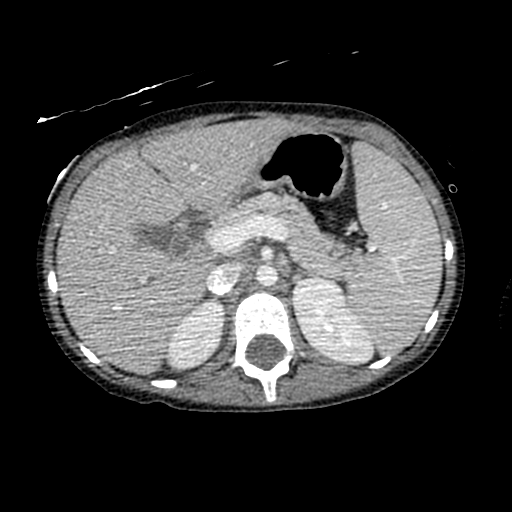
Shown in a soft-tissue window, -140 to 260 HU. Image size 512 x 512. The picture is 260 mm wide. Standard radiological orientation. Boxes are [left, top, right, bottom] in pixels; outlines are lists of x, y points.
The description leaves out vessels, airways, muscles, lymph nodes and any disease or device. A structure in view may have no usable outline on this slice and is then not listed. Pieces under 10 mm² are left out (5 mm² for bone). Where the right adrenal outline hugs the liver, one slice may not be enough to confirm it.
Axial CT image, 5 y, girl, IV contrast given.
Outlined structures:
Liver: outline 258,119 284,120 301,127 280,137 265,153 248,181 225,202 213,208 183,211 164,223 143,224 137,229 141,239 158,252 177,258 204,255 213,262 199,298 169,330 159,364 150,371 138,372 104,358 82,339 73,326 58,280 59,240 75,193 96,167 134,145 189,130
Gallbladder: outline 193,211 200,212 208,224 200,236 197,248 190,254 177,255 166,252 148,242 140,231 143,226 155,226 168,227 177,232 185,232 190,226 190,223 186,218 186,214
Right kidney: outline 210,298 218,300 223,309 223,325 219,343 213,353 201,364 187,370 175,369 166,360 166,351 172,332 181,320 200,303
Pancreas: outline 261,194 282,194 297,200 305,207 323,235 349,250 369,255 371,263 360,276 350,281 324,277 303,266 294,248 288,226 278,215 262,212 229,221 220,219 221,214 228,208
Spinal canal: outline 259,337 272,338 279,344 281,348 281,355 279,359 272,365 259,366 255,364 249,357 249,345 253,340
Stomach: outline 302,132 324,132 338,138 346,146 343,182 337,195 330,200 316,200 286,190 262,188 253,182 255,173 276,144 288,136
Left kidney: outline 304,278 322,278 339,286 350,312 372,342 374,352 370,360 361,365 342,363 324,355 306,339 296,319 292,301 296,283
Spleen: outline 356,140 378,147 410,174 429,203 441,246 441,277 433,305 414,340 388,356 382,353 354,312 346,293 346,287 364,275 378,254 358,212 351,152
Bones: [48, 271, 58, 292]; [80, 345, 99, 363]; [152, 380, 175, 388]; outline 253,294 269,294 284,304 283,308 286,310 293,344 288,349 272,333 257,333 248,342 244,351 244,359 248,363 265,371 270,370 286,356 290,356 287,363 288,370 276,378 275,399 272,401 268,401 266,398 264,387 258,378 247,375 240,365 234,365 237,343 236,335 233,332 236,327 235,313 242,301; [370, 356, 390, 368]; [425, 311, 437, 331]; [445, 240, 453, 259]
Skin surface: outline 212,100 323,102 347,106 388,124 427,161 455,209 463,237 465,273 455,316 435,352 420,367 376,393 327,407 263,413 208,413 158,403 141,403 115,395 97,385 66,356 46,321 36,277 40,228 56,179 73,158 107,134 155,112